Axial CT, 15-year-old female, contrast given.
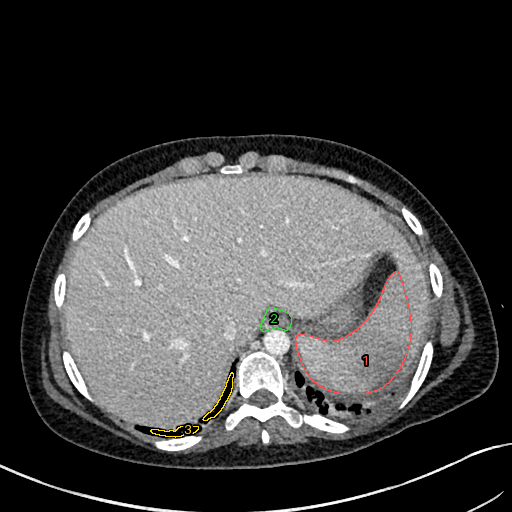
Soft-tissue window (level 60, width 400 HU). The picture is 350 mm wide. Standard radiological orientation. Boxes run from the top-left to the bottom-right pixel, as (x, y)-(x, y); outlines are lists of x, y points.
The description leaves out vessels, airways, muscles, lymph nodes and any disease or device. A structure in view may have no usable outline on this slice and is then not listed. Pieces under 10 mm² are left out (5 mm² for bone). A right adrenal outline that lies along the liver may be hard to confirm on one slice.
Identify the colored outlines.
1: spleen
2: esophagus
3: right lung
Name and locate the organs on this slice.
| Label | Position |
|---|---|
| Spinal canal | outline (260, 389) (268, 390) (273, 393) (276, 397) (275, 402) (265, 407) (252, 405) (248, 401) (247, 397) |
| Right lung | outline (187, 424) (198, 426) (198, 429) (193, 433) (175, 437) (159, 435) (152, 433) (150, 431) (151, 429) (174, 431) (178, 427); outline (231, 372) (233, 373) (232, 388) (223, 407) (214, 417) (211, 417) (207, 420) (203, 420) (203, 417) (214, 407) (220, 398) |
| Left lung | (350, 405)-(359, 411) |
| Esophagus | outline (269, 307) (274, 307) (289, 313) (291, 316) (291, 324) (287, 330) (277, 327) (265, 331) (262, 331) (260, 329) (260, 324) (266, 310) |
| Liver | outline (260, 173) (303, 176) (340, 186) (378, 209) (401, 232) (417, 256) (429, 285) (426, 326) (412, 364) (403, 370) (413, 335) (406, 286) (396, 263) (387, 253) (381, 252) (375, 255) (342, 296) (313, 317) (268, 306) (254, 336) (234, 354) (217, 399) (209, 410) (193, 421) (178, 426) (141, 425) (99, 404) (76, 367) (64, 330) (64, 299) (70, 265) (87, 229) (111, 204) (149, 186) (204, 176) |
| Spleen | outline (395, 271) (403, 284) (411, 320) (409, 346) (398, 371) (383, 387) (366, 393) (334, 392) (314, 382) (300, 361) (296, 336) (304, 334) (327, 341) (346, 336) (369, 316) (387, 279) |
| Stomach | outline (356, 285) (359, 285) (362, 290) (363, 320) (355, 328) (334, 339) (324, 339) (304, 331) (304, 326) (307, 322) (322, 315) (330, 309) |
| Skeleton | outline (61, 274) (63, 274) (65, 277) (65, 289) (62, 304) (58, 306) (56, 304) (54, 297) (54, 285) (56, 279); outline (65, 352) (67, 352) (72, 358) (90, 399) (82, 394) (70, 379) (63, 361) (63, 355); outline (86, 214) (88, 214) (89, 216) (89, 225) (85, 231) (75, 240) (73, 238) (74, 229) (80, 219); outline (186, 436) (200, 437) (200, 439) (196, 443) (185, 449) (173, 451) (162, 449) (158, 447) (156, 444) (156, 442) (184, 438); (221, 165)-(241, 173); outline (256, 352) (263, 352) (273, 357) (278, 363) (284, 381) (281, 401) (288, 408) (302, 418) (305, 415) (317, 414) (340, 423) (347, 429) (340, 433) (328, 432) (303, 420) (298, 427) (294, 427) (280, 415) (274, 415) (265, 421) (247, 415) (231, 429) (227, 429) (226, 420) (228, 417) (245, 403) (263, 409) (279, 400) (273, 392) (265, 387) (260, 387) (246, 398) (240, 392) (239, 366) (245, 357); (262, 430)-(269, 443); outline (428, 342) (431, 344) (432, 347) (432, 356) (425, 377) (415, 393) (401, 407) (400, 406) (410, 391) (412, 386) (412, 380) (418, 368) (422, 352) (424, 350) (425, 345); outline (402, 209) (407, 210) (419, 222) (422, 229) (422, 232) (420, 234) (416, 233) (410, 227) (402, 213); outline (431, 264) (433, 264) (439, 270) (442, 277) (442, 290) (439, 296) (434, 292) (430, 280) (429, 267) |
| Outer skin contour | outline (254, 134) (308, 136) (351, 146) (396, 170) (429, 201) (464, 249) (487, 297) (498, 349) (497, 368) (491, 383) (464, 405) (369, 447) (331, 459) (296, 465) (283, 464) (262, 469) (174, 469) (115, 459) (67, 441) (43, 421) (34, 407) (20, 357) (20, 332) (28, 290) (42, 248) (59, 216) (94, 175) (134, 152) (186, 138) |